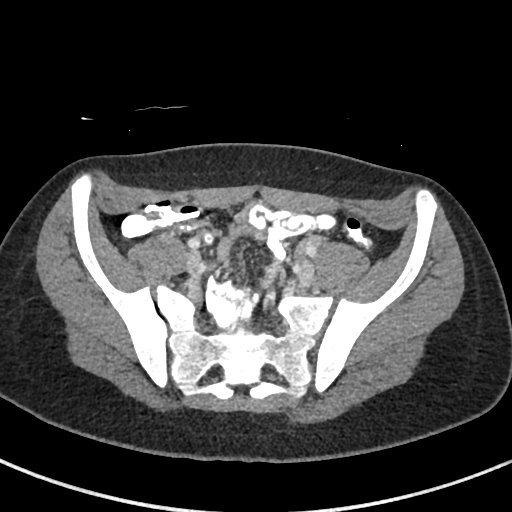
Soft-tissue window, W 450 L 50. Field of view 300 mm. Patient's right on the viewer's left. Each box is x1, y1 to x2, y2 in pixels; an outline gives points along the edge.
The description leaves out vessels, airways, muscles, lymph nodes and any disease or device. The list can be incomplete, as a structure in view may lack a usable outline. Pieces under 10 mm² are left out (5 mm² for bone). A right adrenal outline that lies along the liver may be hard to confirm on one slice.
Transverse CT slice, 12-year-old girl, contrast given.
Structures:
- Small intestine: outline [253, 197, 287, 212, 332, 214, 337, 224, 328, 231, 296, 236, 290, 243, 279, 275, 260, 299, 251, 323, 241, 330, 226, 331, 213, 323, 206, 310, 207, 276, 213, 274, 219, 284, 231, 280, 236, 288, 250, 289, 273, 261, 272, 250, 250, 237, 240, 236, 233, 243, 228, 258, 208, 271, 210, 262, 217, 257, 219, 238, 204, 226, 182, 233, 174, 232, 171, 226, 208, 217, 225, 235, 234, 215]
- Large intestine: outline [167, 198, 180, 203, 189, 203, 198, 206, 200, 209, 199, 216, 136, 237, 129, 238, 122, 234, 120, 225, 126, 216, 142, 206]; outline [347, 214, 355, 214, 361, 220, 363, 224, 363, 231, 373, 242, 373, 247, 370, 251, 364, 251, 350, 242, 343, 235, 341, 227]
- Bones: outline [82, 176, 87, 176, 90, 181, 88, 232, 101, 270, 108, 281, 120, 291, 131, 293, 148, 286, 155, 312, 165, 324, 167, 378, 162, 387, 141, 364, 124, 321, 81, 258, 74, 233, 72, 185]; outline [160, 285, 192, 303, 194, 330, 203, 336, 234, 334, 242, 330, 255, 336, 263, 333, 275, 338, 284, 337, 290, 333, 290, 325, 278, 306, 285, 294, 331, 297, 332, 302, 321, 327, 310, 336, 314, 343, 305, 352, 310, 379, 303, 386, 304, 392, 299, 396, 279, 392, 254, 398, 250, 394, 253, 387, 250, 383, 227, 383, 225, 385, 233, 392, 225, 399, 211, 392, 187, 395, 180, 387, 183, 384, 172, 375, 175, 354, 169, 339, 175, 332, 158, 305, 157, 288] with a hole [216, 362, 224, 368, 225, 379, 195, 389, 192, 384] with a hole [265, 362, 273, 364, 284, 374, 288, 383, 277, 386, 263, 382, 258, 376]; outline [421, 190, 426, 190, 432, 196, 436, 209, 419, 271, 412, 282, 361, 331, 339, 373, 326, 388, 319, 391, 315, 385, 318, 351, 340, 300, 344, 298, 357, 303, 373, 302, 395, 283, 413, 247, 417, 228, 416, 199]
- Skin surface: outline [219, 142, 287, 144, 326, 150, 420, 174, 447, 190, 478, 230, 510, 302, 510, 388, 482, 415, 442, 433, 372, 453, 304, 463, 196, 461, 131, 451, 64, 431, 2, 400, 0, 242, 1, 236, 29, 200, 58, 171, 82, 158]